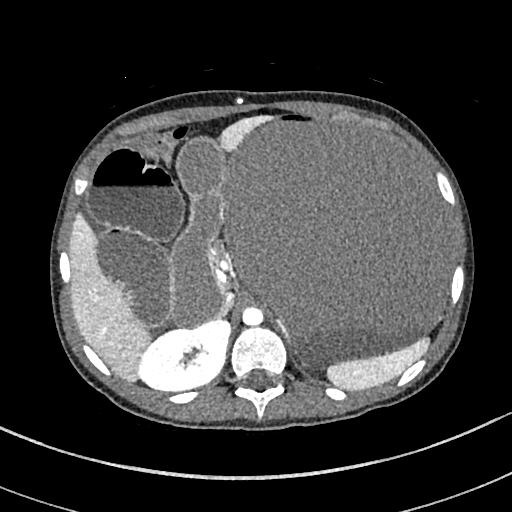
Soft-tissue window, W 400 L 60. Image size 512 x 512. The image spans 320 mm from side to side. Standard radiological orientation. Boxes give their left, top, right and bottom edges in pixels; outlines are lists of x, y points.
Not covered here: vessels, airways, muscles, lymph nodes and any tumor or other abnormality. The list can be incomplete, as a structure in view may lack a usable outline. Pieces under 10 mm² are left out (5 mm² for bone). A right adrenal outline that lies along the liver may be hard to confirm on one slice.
CT, axial slice, girl aged 9, with contrast.
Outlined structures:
[{"structure": "liver", "location": ["outline (79, 213) (93, 232) (100, 270) (118, 287) (133, 317) (149, 336) (137, 363) (137, 379) (132, 381) (117, 374) (106, 363) (83, 336) (76, 322) (69, 244)", "outline (255, 116) (273, 117) (267, 121) (258, 124) (243, 138) (236, 147) (231, 151) (227, 151) (222, 146) (220, 141) (222, 132) (227, 127) (237, 121)"]},
{"structure": "small intestine", "location": ["outline (115, 148) (137, 152) (165, 169) (183, 198) (183, 218) (169, 250) (169, 315) (162, 325) (155, 327) (145, 325) (136, 317) (124, 292) (115, 280) (104, 273) (98, 260) (98, 242) (88, 212) (86, 192) (95, 168)"]},
{"structure": "large intestine", "location": ["outline (177, 126) (191, 126) (191, 129) (186, 136) (176, 144) (169, 167) (162, 166) (136, 149) (123, 147) (116, 144) (121, 138)"]},
{"structure": "right kidney", "location": ["outline (217, 320) (227, 321) (231, 333) (226, 344) (223, 366) (215, 378) (201, 386) (179, 391) (154, 389) (142, 380) (138, 373) (139, 365) (145, 351) (155, 340) (172, 330) (192, 330)"]},
{"structure": "duodenum", "location": ["outline (200, 135) (213, 140) (226, 161) (221, 192) (221, 225) (207, 248) (211, 271) (223, 301) (214, 317) (193, 328) (183, 328) (176, 324) (172, 314) (171, 255) (175, 241) (190, 224) (191, 200) (178, 178) (176, 160) (182, 147)"]},
{"structure": "pancreas", "location": ["left=209, top=254, right=215, bottom=267"]},
{"structure": "right adrenal gland", "location": ["left=218, top=301, right=233, bottom=318"]},
{"structure": "stomach", "location": ["outline (283, 114) (306, 114) (381, 129) (400, 140) (432, 173) (438, 193) (453, 211) (459, 251) (441, 314) (416, 341) (385, 353) (326, 365) (307, 365) (296, 355) (284, 321) (260, 302) (241, 279) (225, 236) (224, 191) (229, 162) (248, 136)"]},
{"structure": "spinal canal", "location": ["outline (253, 370) (264, 371) (267, 380) (266, 384) (263, 387) (254, 388) (249, 384) (248, 376) (250, 372)"]},
{"structure": "left adrenal gland", "location": ["outline (275, 319) (279, 320) (286, 329) (290, 340) (289, 343)"]},
{"structure": "spleen", "location": ["outline (425, 337) (430, 339) (427, 351) (404, 370) (378, 385) (358, 390) (344, 390) (333, 383) (326, 374) (328, 368) (332, 365) (391, 354) (407, 348)"]},
{"structure": "bones", "location": ["left=60, top=253, right=70, bottom=281", "left=76, top=179, right=87, bottom=193", "outline (84, 346) (89, 347) (96, 354) (108, 370) (109, 374) (102, 372) (90, 361) (84, 351)", "left=170, top=392, right=197, bottom=403", "outline (256, 327) (269, 330) (280, 339) (285, 351) (285, 363) (279, 373) (271, 372) (263, 367) (253, 367) (241, 376) (238, 376) (232, 364) (234, 344) (245, 330)", "outline (279, 384) (282, 386) (283, 391) (279, 395) (270, 399) (267, 402) (264, 406) (261, 416) (258, 415) (257, 408) (251, 400) (241, 397) (235, 393) (239, 387) (251, 389) (261, 393) (267, 389) (275, 388)", "left=326, top=388, right=345, bottom=400", "outline (421, 360) (423, 360) (424, 363) (419, 372) (409, 381) (399, 385) (398, 383) (403, 373) (409, 367)", "outline (439, 173) (445, 177) (451, 188) (453, 194) (453, 203) (448, 201) (442, 195) (438, 184)", "outline (459, 267) (463, 274) (463, 283) (460, 294) (457, 300) (454, 302) (452, 297) (451, 284) (454, 273) (456, 269)"]},
{"structure": "skin surface", "location": ["outline (201, 90) (322, 90) (371, 98) (405, 115) (440, 153) (457, 180) (469, 216) (473, 242) (473, 286) (459, 343) (443, 369) (421, 391) (395, 405) (326, 425) (273, 433) (194, 430) (154, 423) (128, 413) (94, 388) (74, 367) (58, 335) (50, 291) (52, 233) (68, 176) (96, 134) (120, 114) (153, 100)"]}]